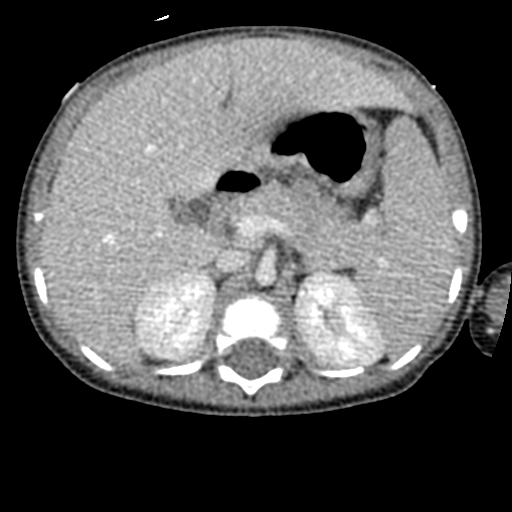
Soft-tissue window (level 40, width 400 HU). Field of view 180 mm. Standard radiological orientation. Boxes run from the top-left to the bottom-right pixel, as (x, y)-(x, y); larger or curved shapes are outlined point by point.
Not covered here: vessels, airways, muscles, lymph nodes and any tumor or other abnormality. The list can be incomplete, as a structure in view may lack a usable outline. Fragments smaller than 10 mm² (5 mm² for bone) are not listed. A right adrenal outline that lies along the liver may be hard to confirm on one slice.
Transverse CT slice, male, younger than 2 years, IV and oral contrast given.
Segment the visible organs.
[{"structure": "liver", "location": ["outline (251, 37) (311, 42) (367, 62) (390, 76) (408, 94) (419, 115) (373, 105) (322, 105) (300, 109) (269, 126) (237, 161) (226, 165) (215, 176) (210, 191) (197, 192) (188, 198) (167, 195) (164, 204) (175, 225) (202, 228) (222, 247) (209, 263) (165, 273) (137, 295) (131, 306) (131, 319) (141, 361) (136, 365) (111, 363) (56, 327) (38, 257) (46, 205) (68, 141) (86, 110) (124, 78) (190, 50)"]},
{"structure": "right kidney", "location": ["outline (183, 269) (204, 271) (215, 284) (216, 298) (209, 326) (200, 346) (188, 357) (176, 360) (152, 357) (143, 352) (137, 342) (134, 302) (155, 281)"]},
{"structure": "gallbladder", "location": ["(167, 194)-(211, 227)"]},
{"structure": "duodenum", "location": ["outline (238, 163) (243, 163) (259, 172) (263, 177) (264, 187) (236, 199) (224, 212) (219, 222) (219, 232) (225, 243) (222, 244) (216, 241) (208, 233) (208, 223) (212, 212) (212, 192) (214, 184) (220, 174) (225, 169)"]},
{"structure": "pancreas", "location": ["outline (274, 184) (283, 184) (323, 198) (343, 209) (357, 222) (379, 229) (381, 243) (370, 262) (363, 268) (325, 267) (316, 262) (298, 238) (271, 213) (245, 215) (237, 225) (233, 241) (226, 240) (221, 223) (228, 210) (239, 200)"]},
{"structure": "spinal canal", "location": ["(226, 337)-(276, 380)"]},
{"structure": "stomach", "location": ["outline (324, 106) (357, 108) (377, 124) (381, 140) (379, 165) (361, 196) (346, 199) (299, 168) (258, 169) (242, 161) (249, 148) (274, 124) (296, 112)"]},
{"structure": "left kidney", "location": ["outline (316, 271) (342, 273) (351, 280) (385, 343) (385, 351) (376, 363) (326, 369) (311, 365) (301, 354) (293, 323) (294, 304) (302, 280)"]},
{"structure": "spleen", "location": ["outline (399, 113) (407, 115) (418, 125) (441, 170) (449, 196) (458, 261) (445, 304) (435, 324) (409, 350) (391, 359) (387, 341) (366, 306) (354, 277) (371, 264) (384, 243) (386, 219) (381, 205) (383, 176) (380, 170) (385, 157) (385, 128)"]},
{"structure": "bones", "location": ["(34, 268)-(47, 302)", "outline (82, 346) (85, 346) (90, 349) (108, 364) (111, 369) (104, 369) (94, 363) (82, 351)", "(157, 361)-(201, 374)", "outline (253, 297) (257, 297) (259, 300) (273, 307) (279, 318) (279, 322) (271, 337) (284, 338) (286, 341) (285, 346) (280, 349) (263, 337) (248, 336) (236, 340) (220, 352) (216, 340) (217, 336) (219, 334) (224, 336) (229, 335) (223, 329) (226, 309) (238, 300)", "(219, 366)-(282, 394)", "(321, 367)-(363, 377)", "outline (417, 345) (420, 348) (412, 359) (395, 369) (391, 367) (401, 357)", "(448, 268)-(461, 302)", "(453, 210)-(467, 232)"]},
{"structure": "skin surface", "location": ["outline (234, 25) (306, 26) (363, 38) (407, 60) (439, 92) (459, 126) (476, 181) (483, 241) (479, 273) (485, 276) (499, 266) (510, 267) (507, 300) (510, 310) (497, 331) (490, 353) (482, 352) (473, 343) (466, 321) (455, 338) (456, 345) (413, 384) (393, 396) (326, 412) (221, 416) (167, 409) (110, 395) (79, 379) (49, 350) (30, 319) (22, 295) (16, 265) (15, 230) (24, 178) (52, 116) (74, 85) (114, 58) (171, 36)"]}]